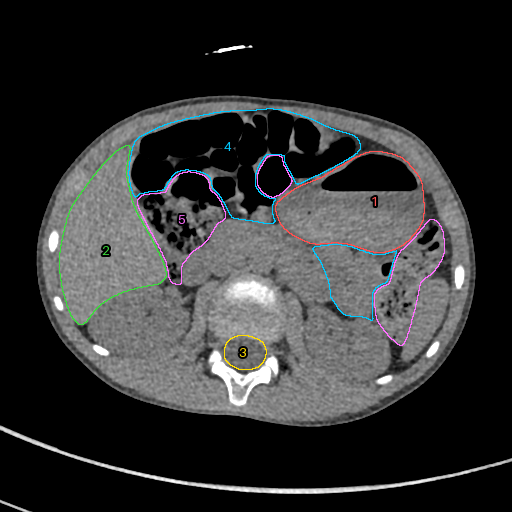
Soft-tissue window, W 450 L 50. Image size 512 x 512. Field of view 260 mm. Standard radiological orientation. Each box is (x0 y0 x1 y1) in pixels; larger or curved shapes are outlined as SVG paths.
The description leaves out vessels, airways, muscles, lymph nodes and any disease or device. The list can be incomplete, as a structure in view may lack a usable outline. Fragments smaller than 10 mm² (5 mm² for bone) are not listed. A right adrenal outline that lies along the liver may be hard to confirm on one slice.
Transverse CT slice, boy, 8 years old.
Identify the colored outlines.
1: stomach
2: liver
3: spinal canal
4: small intestine
5: large intestine
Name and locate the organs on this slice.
Liver: outline M125 145L130 147L126 176L131 198L159 252L166 276L158 284L130 289L111 297L86 322L78 324L66 305L59 273V252L66 218L96 171Z
Right kidney: outline M147 288L159 289L163 302L182 306L188 311L189 323L178 340L144 353L120 355L92 338L89 333L90 324L104 305L120 296Z
Small intestine: outline M266 108L300 114L352 134L359 140L360 149L343 162L298 184L283 155L267 154L257 168L255 185L265 196L275 198L273 223L231 217L212 188L210 178L195 170L176 172L162 190L133 195L128 170L132 146L139 136L164 124L203 114Z; outline M328 244L352 246L373 254H384L396 250L387 281L376 287L372 293V320L343 314L330 297L328 280L312 249L314 246Z
Large intestine: outline M187 171L202 174L208 179L210 189L221 201L225 218L182 264L181 283L175 284L168 277L166 262L138 208L137 199L143 194L164 192L176 175Z; (257 155 292 197); outline M429 219L436 220L441 226L444 253L435 270L420 283L407 337L404 343L399 345L387 335L376 319L374 293L389 282L398 253Z
Duodenum: outline M227 221L272 225L306 246L317 260L325 278L328 290L325 300L316 304L304 300L290 287L273 260L265 254L230 259L217 266L201 282L195 285L184 282L182 273L188 260Z
Spinal canal: (224 335 266 369)
Stomach: outline M369 151L402 157L421 180L423 220L408 241L389 251L373 252L346 243H309L283 228L275 211L277 201L294 188Z
Left kidney: outline M313 317L325 318L332 322L362 318L371 323L389 344L390 362L386 370L377 377L360 381L339 376L319 365L311 357L304 338V323Z
Spleen: outline M437 277L443 278L448 288V300L445 313L433 335L421 351L413 358L406 361L402 357V354L412 329L422 286L428 279Z
Bones: (48 232 57 250); (54 298 62 308); (95 346 106 354); outline M214 352H217L220 355L222 361L229 368L243 376L258 370L269 358L272 357L276 360L277 370L270 375L267 382L256 384L247 394L245 402L241 405H237L230 400L228 389L223 379L212 370V362L210 358Z; (230 281 273 303); (380 376 389 383); (427 343 438 355); (454 267 463 286)
Skin surface: outline M207 96H249L313 103L368 114L410 131L434 154L467 216L473 242L475 279L469 312L457 341L435 372L410 393L362 419L316 427L191 413L141 401L118 391L89 370L61 340L46 313L36 268L40 225L60 178L95 138L120 120L160 104Z